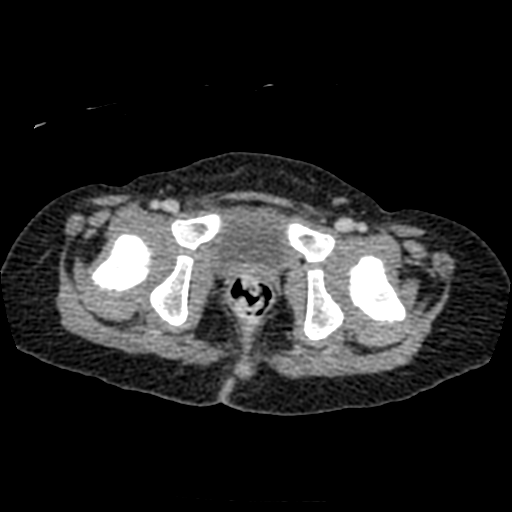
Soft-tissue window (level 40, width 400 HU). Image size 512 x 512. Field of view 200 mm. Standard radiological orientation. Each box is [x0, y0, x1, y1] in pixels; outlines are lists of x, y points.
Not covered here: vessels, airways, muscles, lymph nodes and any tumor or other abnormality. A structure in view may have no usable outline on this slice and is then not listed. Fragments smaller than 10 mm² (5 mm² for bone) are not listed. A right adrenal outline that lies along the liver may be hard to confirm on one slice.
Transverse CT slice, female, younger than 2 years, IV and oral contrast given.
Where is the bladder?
Outline 233,207 271,209 284,216 289,249 289,261 284,267 271,271 249,266 235,269 223,276 217,273 214,267 214,250 221,229 222,216.
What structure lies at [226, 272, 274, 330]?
Rectum.
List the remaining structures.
Head of the right femur: [93, 234, 148, 289]
Head of the left femur: [350, 256, 404, 320]
Remaining bones: outline 180,255 188,256 192,259 186,298 187,315 181,324 172,325 163,319 156,311 150,301 150,295 155,288 173,272 176,266 177,257; [171, 214, 219, 249]; [288, 223, 334, 262]; [304, 269, 343, 340]
Body surface (skin): outline 229,152 267,153 308,162 386,206 430,212 476,233 510,270 506,302 510,302 510,306 487,358 464,374 398,401 316,414 266,415 220,406 184,404 124,389 46,363 21,347 1,306 1,302 5,302 1,257 40,209 76,188 123,182